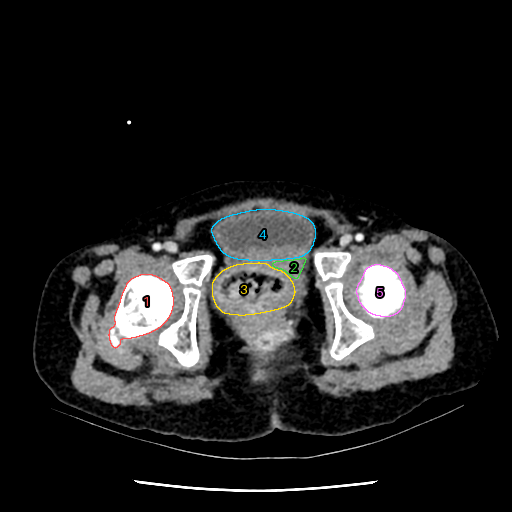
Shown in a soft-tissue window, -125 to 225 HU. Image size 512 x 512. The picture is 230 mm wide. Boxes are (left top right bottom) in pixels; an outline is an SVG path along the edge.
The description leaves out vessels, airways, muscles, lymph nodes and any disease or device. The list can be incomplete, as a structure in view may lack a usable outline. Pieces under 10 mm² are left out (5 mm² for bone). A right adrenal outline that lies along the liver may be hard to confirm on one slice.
Axial CT image, female, 3 years old, contrast-enhanced.
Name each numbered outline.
1: right femoral head
2: uterus and cervix
3: rectum
4: urinary bladder
5: left femoral head
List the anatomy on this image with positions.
Right femoral head: outline M140 274L155 275L169 284L173 296L171 313L157 329L136 337L123 338L115 348L109 340V329L115 323L114 315L126 283Z
Urinary bladder: outline M256 209L288 211L308 218L315 228V238L310 250L299 257L271 260L237 259L223 253L214 240L212 226L226 216Z
Rectum: outline M258 262L281 270L290 278L295 291L291 302L278 309L254 314L238 315L222 312L216 306L212 296V282L215 277L230 266Z
Uterus and cervix: (272 257 306 278)
Left femoral head: outline M374 264L387 266L395 271L405 289L403 305L401 309L393 315L380 316L372 314L368 312L358 300L356 293L357 285L365 269Z
Other bones: outline M184 288H193L200 292L195 322V339L199 356L198 360L190 366L182 365L167 348L158 343L160 334L175 323L184 312Z; outline M201 256L209 257V271L202 279L201 285H197L193 282L185 284L182 283L174 272L172 265L175 262L186 258L192 257L195 259H199Z; outline M332 250L347 252L350 255V260L348 262V267L342 276H330L324 280L315 264L316 255H327Z; outline M334 282H339L342 285V300L346 309L355 318L371 326L374 334L371 339L360 344L338 360L330 353L334 342L336 328L334 313L325 290L326 286Z
Skin surface: outline M249 180L296 182L367 200L395 212L453 246L475 273L495 325L493 347L478 378L457 393L432 400L391 423L365 431L342 436L277 432L231 443L186 440L128 429L82 413L60 401L41 379L33 356L40 298L56 265L72 252L106 238L132 218L152 208L204 188Z